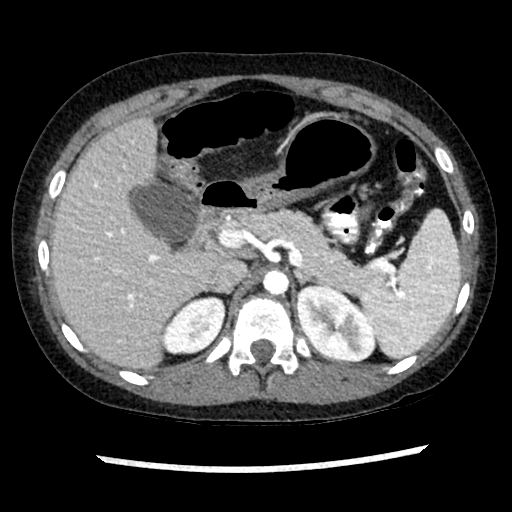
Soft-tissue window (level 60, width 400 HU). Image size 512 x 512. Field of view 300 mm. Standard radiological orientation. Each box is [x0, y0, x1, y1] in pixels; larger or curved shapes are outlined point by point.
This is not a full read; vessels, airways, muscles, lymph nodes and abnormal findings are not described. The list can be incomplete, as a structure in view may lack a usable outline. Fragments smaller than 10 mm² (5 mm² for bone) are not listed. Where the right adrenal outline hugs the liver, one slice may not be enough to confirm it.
Axial CT image, male, 10 years old, with intravenous contrast.
Structures:
Liver at outline 146,116 155,124 156,170 154,179 140,181 127,192 127,202 135,222 148,236 166,244 172,251 215,251 225,254 228,259 218,267 208,289 183,303 164,323 160,332 162,357 159,363 150,369 135,369 103,360 77,334 56,294 51,250 62,196 88,149 112,128; 80.9 cm². Gallbladder: outline 144,182 161,182 175,186 194,200 199,210 199,218 187,237 175,243 165,242 152,236 142,227 134,215 129,197 131,191; 11.0 cm². Large intestine at outline 245,88 279,89 292,94 297,103 293,122 266,137 206,154 199,161 206,181 197,198 182,186 162,178 158,172 158,122 192,103; outline 400,137 408,138 418,145 427,172 427,184 423,193 413,201 410,208 399,216 393,231 383,238 378,249 372,255 368,255 364,252 363,247 377,208 382,203 394,200 400,195 392,158 392,145; 38.4 cm². Right kidney: outline 207,296 215,296 223,302 225,314 218,334 207,347 200,351 187,354 169,353 162,344 164,328 174,314 185,304 195,298; 9.3 cm². The duodenum is at outline 204,210 227,213 219,224 218,234 213,239 208,240 199,248 183,248 182,245 200,223; 3.0 cm². Stomach: outline 321,117 351,120 373,137 377,152 366,170 309,197 270,209 230,211 207,209 200,205 202,188 208,182 248,178 277,168 296,129; 29.7 cm². Pancreas: outline 282,208 309,215 330,245 357,265 369,270 375,267 382,269 387,277 384,285 355,296 308,273 302,266 302,252 293,241 279,237 264,240 240,225 221,227 225,217 230,214 259,214; 17.2 cm². Spinal canal at outline 259,338 268,338 275,343 275,352 272,357 267,361 260,361 256,359 250,351 251,343. Left adrenal gland at outline 294,269 297,269 308,277 323,282 327,285 326,286 306,280 301,286 293,272. The left kidney is at outline 306,286 323,286 339,292 363,313 371,326 375,340 373,352 367,358 360,361 333,359 321,353 312,344 302,329 297,309 298,293; 14.8 cm². Small intestine at outline 345,191 351,191 361,205 371,199 376,203 361,239 350,246 341,245 335,241 327,232 319,215 321,208 330,199; 7.2 cm². Spleen: outline 435,207 445,213 455,236 460,263 457,294 443,323 430,339 410,354 392,358 381,349 360,298 387,286 393,292 398,290 400,268 412,240; 28.7 cm². The bones are at [38, 241, 49, 269]; [49, 171, 65, 197]; [62, 324, 83, 350]; [120, 371, 147, 385]; [206, 337, 230, 362]; outline 257,298 279,303 288,317 293,333 291,351 297,362 297,366 291,373 285,372 281,364 275,364 271,361 276,350 275,344 264,337 256,339 250,344 250,352 255,360 252,363 241,363 239,371 235,375 230,368 230,356 234,349 234,330 239,311 244,304; [296, 338, 309, 355]; [388, 356, 415, 373]; [436, 148, 452, 172]; [456, 284, 469, 312]; [463, 211, 473, 233]. The skin surface is at outline 175,52 328,52 366,58 411,79 452,119 473,151 491,195 497,230 497,257 491,295 479,327 463,357 438,384 385,409 336,421 282,425 188,422 137,415 102,405 77,390 48,360 26,321 12,264 12,211 26,161 53,115 85,84 123,64.